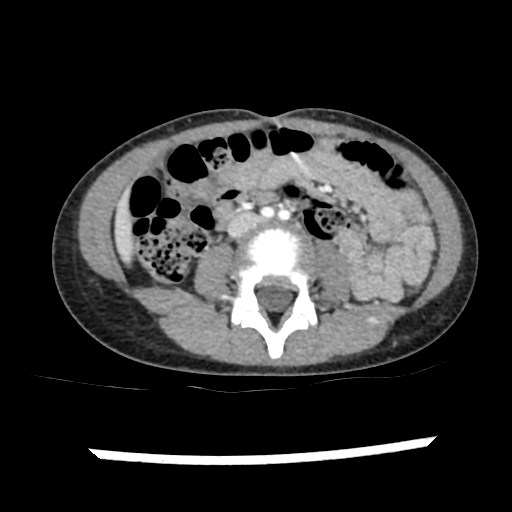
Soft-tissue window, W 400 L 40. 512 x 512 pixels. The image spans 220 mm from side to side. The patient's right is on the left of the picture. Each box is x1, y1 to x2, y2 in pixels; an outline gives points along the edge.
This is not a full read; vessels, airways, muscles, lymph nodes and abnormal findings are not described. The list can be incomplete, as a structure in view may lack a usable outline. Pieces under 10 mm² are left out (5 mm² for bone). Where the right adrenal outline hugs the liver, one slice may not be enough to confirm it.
Transverse CT slice, female, 3 years old, contrast-enhanced.
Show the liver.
At x1=115 y1=184 x2=132 y2=263.
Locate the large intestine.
Outline [253, 127, 265, 130, 268, 139, 265, 149, 257, 151, 243, 163, 234, 164, 195, 183, 191, 188, 192, 195, 208, 203, 213, 210, 215, 225, 207, 236, 207, 247, 189, 264, 181, 281, 168, 284, 157, 280, 137, 257, 128, 205, 133, 182, 180, 144]; outline [287, 183, 293, 183, 334, 204, 346, 214, 348, 218, 347, 223, 335, 239, 329, 242, 321, 242, 307, 233, 295, 203, 282, 192, 282, 187].
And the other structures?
Small intestine: outline [275, 127, 294, 128, 315, 136, 370, 140, 389, 152, 408, 171, 429, 214, 435, 242, 429, 269, 422, 282, 416, 285, 407, 283, 403, 297, 395, 302, 381, 299, 361, 301, 353, 296, 346, 262, 337, 245, 339, 236, 350, 223, 358, 231, 361, 245, 367, 253, 379, 245, 372, 239, 366, 210, 330, 183, 295, 177, 274, 187, 253, 191, 221, 218, 216, 216, 210, 202, 194, 194, 196, 184, 245, 164, 264, 151, 269, 145, 269, 131]
Bones: outline [264, 232, 289, 233, 296, 239, 296, 260, 292, 270, 306, 276, 307, 295, 313, 304, 316, 317, 314, 324, 309, 322, 305, 329, 296, 329, 285, 338, 282, 352, 276, 358, 270, 356, 264, 337, 255, 328, 242, 327, 240, 323, 235, 324, 232, 321, 234, 301, 241, 292, 240, 272, 255, 264, 249, 253, 250, 245] with a hole [270, 273, 287, 275, 300, 289, 292, 314, 277, 333, 268, 328, 259, 313, 253, 293, 253, 286, 263, 275]
Skin surface: outline [316, 108, 361, 116, 402, 135, 432, 157, 462, 194, 475, 227, 477, 270, 465, 306, 444, 333, 409, 356, 365, 370, 299, 377, 224, 376, 175, 371, 135, 361, 97, 341, 75, 320, 56, 285, 52, 244, 64, 202, 92, 166, 134, 136, 189, 114, 235, 109, 278, 116]